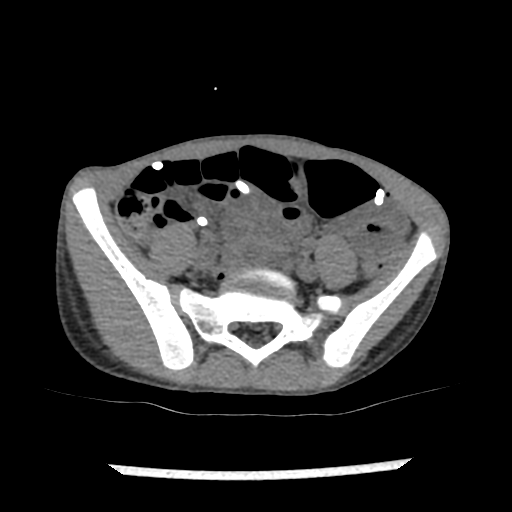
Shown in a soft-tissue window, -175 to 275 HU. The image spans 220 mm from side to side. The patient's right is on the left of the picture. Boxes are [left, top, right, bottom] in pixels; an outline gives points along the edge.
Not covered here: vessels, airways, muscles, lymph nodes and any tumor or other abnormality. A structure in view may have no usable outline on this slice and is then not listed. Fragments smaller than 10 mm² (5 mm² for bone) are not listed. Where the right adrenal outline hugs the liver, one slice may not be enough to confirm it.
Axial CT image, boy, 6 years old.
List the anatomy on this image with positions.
Small bowel: outline 229,149 235,150 238,176 243,182 276,204 305,208 313,218 314,229 302,238 301,252 292,270 250,266 223,279 201,274 198,270 201,242 197,232 182,222 153,229 148,199 137,189 128,187 130,179 150,162 202,157; outline 382,188 389,190 396,197 409,222 407,231 389,246 362,255 344,233 324,232 322,230 325,223 337,220 374,201. The large bowel is at [115, 190, 150, 246]; outline 246,143 301,159 347,160 363,168 380,186 375,196 366,203 336,218 322,219 304,203 280,203 243,180 237,149; outline 403,237 406,238 405,251 401,259 392,268 372,278 365,277 361,274 360,263 365,257 379,254 387,250. Bone: outline 85,188 92,188 95,192 102,219 119,250 146,279 166,287 171,304 191,340 193,358 186,367 172,369 164,364 152,328 141,306 83,222 73,196; outline 183,289 209,298 217,298 227,292 240,292 285,301 302,318 315,319 319,315 319,322 308,338 290,340 254,365 226,345 202,337 180,305 180,292 with a hole 233,321 276,321 282,325 282,329 268,343 252,348 228,331 227,327; [257, 271, 290, 287]; [318, 296, 340, 311]; outline 422,233 425,233 430,239 435,258 406,284 379,315 357,345 349,361 342,366 329,365 323,358 324,344 327,338 343,324 348,314 356,306 377,295 393,281 406,264. The body surface (skin) is at outline 272,136 299,138 378,162 412,180 437,201 447,220 449,247 435,300 415,336 392,359 362,379 325,393 295,397 162,389 121,379 86,361 68,340 56,301 56,230 62,198 70,181 88,168 122,164 196,140 252,140.